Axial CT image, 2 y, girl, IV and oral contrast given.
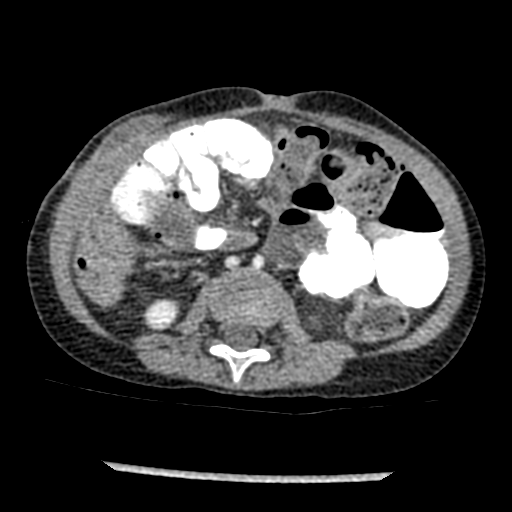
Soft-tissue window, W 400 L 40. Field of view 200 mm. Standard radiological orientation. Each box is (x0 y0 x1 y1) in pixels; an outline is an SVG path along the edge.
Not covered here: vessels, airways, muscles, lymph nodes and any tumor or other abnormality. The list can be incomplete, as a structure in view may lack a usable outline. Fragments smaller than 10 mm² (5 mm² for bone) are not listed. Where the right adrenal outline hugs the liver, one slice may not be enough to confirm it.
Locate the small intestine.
Outline M231 117L255 124L266 136L271 146L272 178L280 190L291 193L313 182L322 184L343 209L363 220H376L383 214L400 177L410 169L431 196L446 224L441 242L447 254L448 271L445 284L435 300L424 308L416 309L386 295L375 278L354 287L341 299L308 291L298 278L299 257L272 259L262 253L270 217L258 201L263 196H271L268 185L262 181L248 187L235 173L226 169H222L218 177L220 195L217 207L205 213L204 217L251 228L257 235V241L231 250L175 251L159 262H152L146 244L155 237L118 214L109 199L114 186L140 153L162 138L188 126Z.
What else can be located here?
- Large intestine: outline M97 204L105 206L132 229L139 243L138 255L125 279L122 303L114 311L101 308L92 302L71 270L80 226L88 212Z; outline M277 123L286 124L291 129L300 123L324 126L332 133V144L343 149L351 148L361 139L374 140L409 165L397 174L381 209L372 217H365L349 208L324 181L308 180L290 191L280 185L274 168L276 153L273 140Z; outline M370 286L375 288L381 295L396 301L405 309L410 321L405 331L390 337L373 340L352 339L345 332L344 323L354 308V303L349 295L360 288Z
- Right kidney: (145 299 177 329)
- Skeleton: outline M220 344L226 345L237 352H245L249 349H263L269 354V358L266 360H255L249 363L243 370L239 379L235 381L230 362L226 358L216 355L210 351V348L212 346Z
- Outer skin contour: outline M224 86L279 94L327 90L352 96L372 106L416 138L457 179L473 207L481 230L485 248V281L469 334L453 358L432 377L404 391L363 399H250L206 391L160 389L122 381L89 369L63 351L48 334L30 293L26 250L36 213L52 185L82 147L110 122L157 102Z